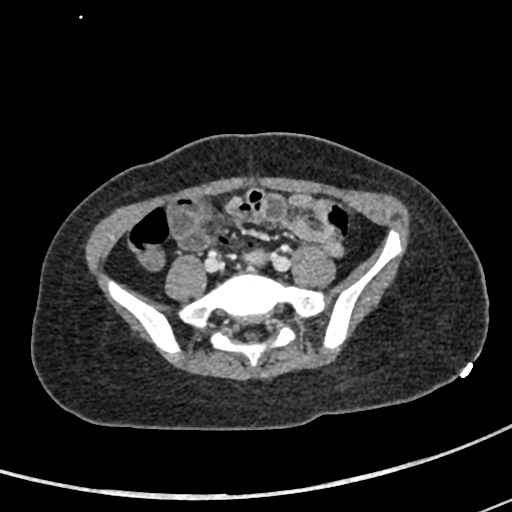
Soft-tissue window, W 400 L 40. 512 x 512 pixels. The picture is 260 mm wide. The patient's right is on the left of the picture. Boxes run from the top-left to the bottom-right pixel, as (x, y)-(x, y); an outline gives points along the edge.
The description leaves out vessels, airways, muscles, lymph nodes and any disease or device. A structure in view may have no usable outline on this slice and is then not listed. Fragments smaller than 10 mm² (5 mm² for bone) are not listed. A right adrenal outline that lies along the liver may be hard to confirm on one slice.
Pediatric CT, axial slice, 4 y, girl, contrast given.
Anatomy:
- Small intestine: outline (253, 187) (279, 194) (285, 199) (297, 193) (308, 194) (345, 206) (353, 218) (342, 240) (344, 255) (340, 258) (329, 256) (319, 244) (299, 238) (278, 221) (255, 223) (245, 220) (224, 225) (222, 233) (214, 236) (215, 245) (201, 251) (183, 249) (173, 237) (172, 217) (167, 205) (170, 200) (197, 196) (223, 214) (230, 199); outline (256, 248) (263, 248) (269, 252) (269, 260) (267, 264) (263, 267) (255, 267) (246, 261) (244, 258) (245, 251)
- Large intestine: outline (158, 206) (163, 206) (168, 211) (171, 226) (169, 235) (159, 245) (165, 253) (165, 262) (159, 270) (151, 270) (141, 264) (131, 252) (127, 235) (130, 228) (139, 219); (211, 200)-(223, 212); (216, 235)-(230, 246); (245, 239)-(255, 248)
- Bones: outline (110, 282) (113, 282) (127, 293) (150, 306) (165, 318) (178, 347) (178, 351) (171, 353) (162, 349) (156, 344) (141, 321) (111, 295) (109, 290); outline (243, 275) (256, 275) (270, 279) (285, 288) (290, 287) (320, 294) (323, 308) (305, 316) (300, 314) (289, 301) (278, 301) (264, 313) (246, 315) (235, 315) (223, 308) (215, 307) (208, 313) (203, 326) (185, 321) (181, 317) (180, 313) (186, 306); outline (216, 333) (220, 333) (223, 336) (225, 336) (234, 345) (249, 346) (258, 344) (263, 345) (264, 348) (259, 353) (255, 364) (253, 365) (251, 363) (250, 358) (242, 351) (220, 349) (215, 347) (212, 342) (212, 337); (274, 327)-(294, 345); outline (391, 231) (395, 232) (399, 237) (400, 251) (390, 258) (363, 286) (353, 303) (343, 340) (333, 348) (327, 347) (324, 343) (326, 332) (338, 298) (343, 291) (356, 283) (376, 263) (386, 245)
- Skin surface: outline (259, 132) (307, 134) (347, 146) (404, 172) (437, 197) (472, 245) (487, 286) (488, 329) (471, 369) (461, 378) (407, 403) (332, 415) (288, 429) (161, 431) (106, 427) (84, 421) (63, 409) (42, 386) (31, 356) (31, 331) (40, 273) (50, 243) (61, 224) (91, 192) (128, 168) (207, 136)